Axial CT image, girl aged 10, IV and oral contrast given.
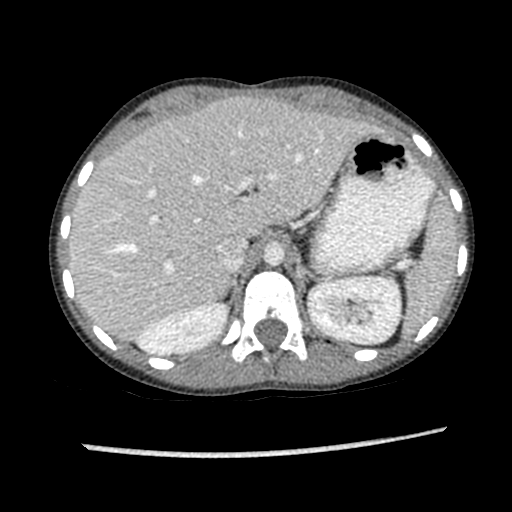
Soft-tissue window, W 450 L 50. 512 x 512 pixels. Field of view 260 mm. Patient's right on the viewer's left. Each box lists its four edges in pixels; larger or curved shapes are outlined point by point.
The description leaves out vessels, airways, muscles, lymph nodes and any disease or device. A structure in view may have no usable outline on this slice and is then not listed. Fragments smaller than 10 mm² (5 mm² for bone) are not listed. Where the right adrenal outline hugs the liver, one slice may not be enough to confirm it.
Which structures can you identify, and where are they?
The liver is at outline (236, 95) (273, 98) (371, 124) (385, 131) (363, 135) (349, 145) (331, 183) (313, 205) (297, 217) (270, 225) (255, 235) (217, 296) (151, 319) (130, 341) (108, 333) (81, 305) (71, 275) (71, 226) (82, 190) (99, 163) (144, 128) (161, 120) (184, 116) (217, 99). Right kidney: outline (217, 301) (227, 305) (227, 318) (218, 337) (203, 349) (184, 355) (159, 356) (148, 353) (137, 345) (138, 336) (156, 320). The right adrenal gland is at left=217, top=275, right=237, bottom=304. Spinal canal: outline (268, 319) (279, 320) (287, 326) (287, 333) (285, 338) (276, 345) (265, 345) (259, 340) (256, 335) (255, 328) (257, 324). Left adrenal gland at outline (293, 245) (296, 246) (298, 250) (301, 263) (304, 268) (312, 275) (320, 277) (322, 279) (319, 282) (315, 282) (309, 279) (305, 283) (305, 291) (302, 289) (296, 275) (296, 262) (293, 251). The left kidney is at outline (356, 276) (386, 277) (399, 286) (400, 317) (393, 333) (381, 343) (357, 344) (330, 337) (316, 328) (308, 313) (307, 296) (314, 286). The stomach is at outline (370, 136) (392, 136) (401, 140) (430, 173) (435, 190) (424, 224) (412, 243) (383, 267) (349, 274) (321, 272) (310, 262) (308, 243) (330, 205) (351, 147). The spleen is at outline (440, 194) (445, 194) (449, 198) (456, 222) (455, 271) (438, 308) (414, 334) (403, 339) (401, 332) (407, 304) (405, 275) (422, 253) (432, 205). Bones: left=60, top=216, right=70, bottom=237; left=62, top=270, right=73, bottom=297; left=78, top=162, right=93, bottom=185; left=93, top=326, right=115, bottom=349; left=149, top=358, right=173, bottom=369; outline (263, 272) (276, 272) (282, 275) (293, 291) (297, 315) (301, 322) (301, 338) (306, 353) (304, 359) (290, 349) (283, 349) (280, 346) (287, 335) (288, 327) (277, 316) (271, 315) (272, 307) (267, 309) (265, 317) (260, 319) (253, 328) (262, 349) (255, 349) (241, 361) (237, 361) (232, 356) (232, 350) (240, 339) (238, 337) (229, 343) (223, 342) (235, 320) (241, 326) (245, 323) (243, 314) (246, 288) (255, 276); left=355, top=350, right=376, bottom=361; left=413, top=134, right=431, bottom=155; left=416, top=317, right=437, bottom=340; left=450, top=189, right=461, bottom=210; left=457, top=246, right=467, bottom=273. Skin surface: outline (290, 76) (335, 78) (378, 95) (429, 135) (459, 177) (471, 206) (474, 249) (467, 287) (449, 325) (425, 352) (400, 369) (333, 392) (273, 390) (214, 397) (191, 396) (150, 387) (111, 368) (82, 342) (71, 327) (56, 297) (50, 273) (51, 220) (62, 187) (75, 163) (117, 110) (154, 86) (182, 78) (222, 78) (252, 83).